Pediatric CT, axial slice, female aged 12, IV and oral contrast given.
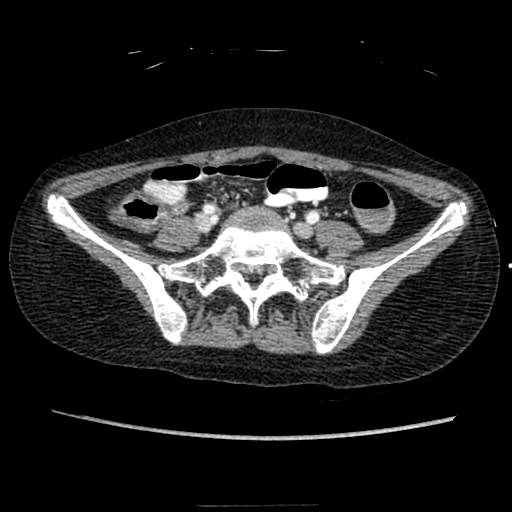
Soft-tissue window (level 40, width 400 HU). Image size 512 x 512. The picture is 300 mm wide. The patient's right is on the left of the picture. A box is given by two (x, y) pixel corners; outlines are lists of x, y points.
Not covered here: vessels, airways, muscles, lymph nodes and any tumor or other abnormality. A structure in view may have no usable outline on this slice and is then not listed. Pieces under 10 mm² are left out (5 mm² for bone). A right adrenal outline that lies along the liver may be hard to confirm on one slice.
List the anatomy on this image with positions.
- Small intestine: outline (258, 160) (275, 160) (323, 171) (327, 179) (327, 196) (321, 200) (274, 207) (264, 202) (264, 180) (218, 176) (189, 182) (186, 185) (185, 198) (170, 206) (142, 188) (152, 170) (166, 165) (227, 164)
- Large intestine: outline (133, 190) (141, 191) (146, 196) (165, 207) (173, 207) (183, 202) (185, 202) (188, 207) (184, 212) (169, 217) (160, 227) (150, 232) (140, 232) (112, 223) (108, 218) (110, 211); (349, 180)-(395, 234)
- Bones: outline (52, 195) (56, 199) (62, 197) (76, 215) (98, 237) (122, 253) (148, 264) (161, 278) (165, 292) (184, 314) (185, 323) (179, 333) (180, 339) (177, 342) (164, 335) (162, 327) (155, 318) (146, 288) (134, 271) (120, 257) (92, 239) (53, 219) (54, 215) (47, 206); outline (230, 227) (252, 233) (284, 232) (299, 250) (309, 256) (337, 268) (342, 266) (344, 275) (336, 284) (319, 281) (304, 299) (284, 289) (272, 293) (258, 306) (257, 322) (253, 323) (248, 305) (229, 282) (204, 295) (192, 283) (171, 279) (160, 272) (158, 268) (163, 264) (169, 266) (203, 253) with a hole (239, 261) (252, 265) (271, 263) (278, 269) (275, 274) (267, 276) (256, 290) (252, 290) (241, 275) (230, 268) (232, 263); outline (460, 202) (466, 209) (466, 212) (461, 215) (462, 224) (445, 231) (388, 266) (371, 283) (355, 309) (347, 328) (335, 345) (328, 351) (319, 352) (312, 334) (316, 315) (326, 302) (342, 295) (348, 289) (350, 275) (355, 270) (376, 267) (402, 254) (432, 228) (450, 204) (458, 205)
- Skin surface: outline (226, 108) (299, 108) (338, 116) (452, 166) (477, 185) (495, 224) (501, 270) (487, 320) (457, 357) (428, 375) (392, 385) (357, 389) (313, 384) (255, 387) (190, 379) (153, 368) (137, 369) (101, 363) (56, 345) (30, 324) (14, 294) (8, 250) (16, 216) (36, 179) (49, 166) (70, 156) (108, 146) (181, 118)